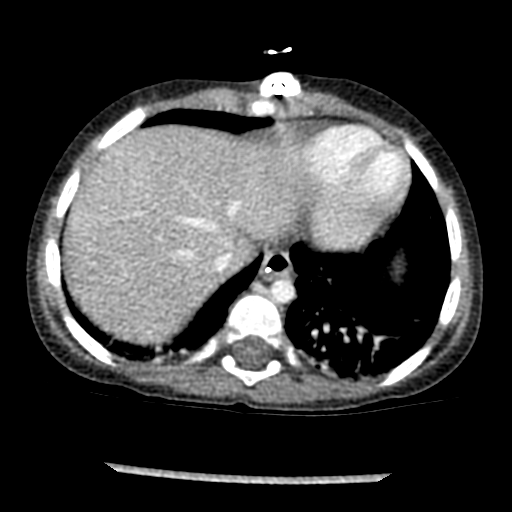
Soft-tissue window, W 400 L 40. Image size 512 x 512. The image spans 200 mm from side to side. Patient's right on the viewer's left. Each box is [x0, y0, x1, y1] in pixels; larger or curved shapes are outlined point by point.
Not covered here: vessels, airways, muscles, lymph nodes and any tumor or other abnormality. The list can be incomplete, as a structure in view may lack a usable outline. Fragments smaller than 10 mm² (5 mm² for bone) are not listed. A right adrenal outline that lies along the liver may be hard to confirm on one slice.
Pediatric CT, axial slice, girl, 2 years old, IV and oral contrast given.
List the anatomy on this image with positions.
[{"structure": "spinal canal", "location": ["outline 249,337 256,337 260,339 269,351 268,359 261,365 249,367 242,365 234,360 232,351 243,340"]},
{"structure": "right lung", "location": ["outline 77,313 84,317 95,329 104,334 107,339 101,341 91,335 76,318 75,315", "outline 179,109 207,110 211,112 225,112 247,118 264,118 268,120 268,123 260,127 253,127 235,132 218,127 188,123 167,122 150,124 148,122 158,114", "outline 257,260 259,261 259,265 255,275 248,285 239,292 229,304 221,325 202,343 195,347 185,345 175,347 177,338 188,328 199,311 212,296 226,282"]},
{"structure": "left lung", "location": ["outline 414,167 433,191 447,234 449,280 437,319 423,342 394,365 366,371 362,367 363,360 359,358 350,372 340,373 327,353 325,336 339,338 342,344 354,348 361,347 369,337 371,365 384,342 398,341 401,336 375,333 351,315 348,322 343,321 334,329 328,319 319,327 313,326 305,341 308,345 299,347 286,331 288,310 299,295 296,287 299,274 290,257 290,249 299,244 314,254 360,259 374,241 386,237 402,212 413,183 with a hole 396,241 402,241 410,248 411,275 400,291 385,292 376,284 374,274"]},
{"structure": "heart", "location": ["outline 347,123 365,124 403,149 410,162 410,185 392,219 367,242 344,251 321,251 313,245 310,237 314,205 312,178 296,150 319,132"]},
{"structure": "esophagus", "location": ["outline 276,250 283,251 288,256 291,263 291,268 286,274 279,277 265,276 262,272 262,266 265,256 269,251"]},
{"structure": "liver", "location": ["outline 164,126 193,126 228,132 285,149 305,170 309,205 305,219 297,227 258,252 211,294 176,336 158,344 141,344 109,333 78,304 64,272 64,240 78,189 98,158 126,136"]},
{"structure": "bones", "location": ["[45, 239, 59, 286]", "[56, 172, 78, 217]", "outline 67,316 71,318 106,351 106,356 110,361 109,363 106,363 97,358 79,342 70,331 67,325 65,319", "outline 139,108 143,110 144,113 144,116 140,122 108,146 97,146 97,144 102,140 104,135 112,127 131,112", "[195, 340, 215, 359]", "[222, 356, 280, 385]", "outline 256,295 271,302 279,316 280,329 274,334 269,334 267,336 269,338 275,338 278,341 276,346 261,336 252,333 230,342 228,341 231,333 240,333 240,331 229,322 232,310 243,298", "[252, 100, 273, 114]", "[288, 347, 295, 363]", "outline 424,349 427,350 427,353 421,362 409,373 393,383 384,383 398,366 417,352", "outline 407,141 422,155 432,169 437,181 437,187 434,188 431,185 429,180 415,160 406,150", "[440, 279, 460, 323]", "[446, 209, 461, 259]"]},
{"structure": "skin surface", "location": ["outline 288,72 343,78 378,90 406,108 449,156 471,205 483,266 479,327 463,360 438,383 415,395 321,415 278,415 244,407 184,405 91,381 66,368 42,342 32,320 26,293 26,252 34,214 44,187 65,149 101,110 140,88 188,78 248,80"]}]